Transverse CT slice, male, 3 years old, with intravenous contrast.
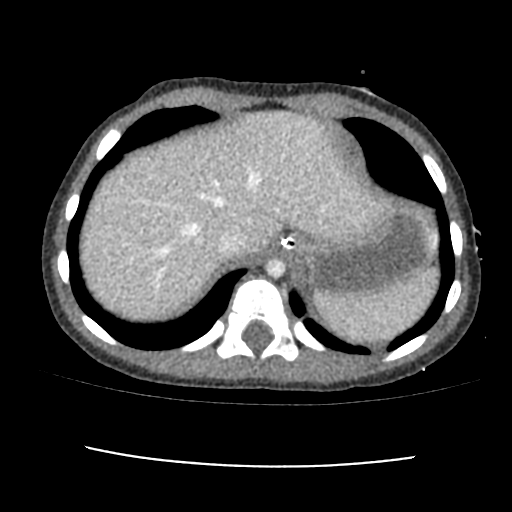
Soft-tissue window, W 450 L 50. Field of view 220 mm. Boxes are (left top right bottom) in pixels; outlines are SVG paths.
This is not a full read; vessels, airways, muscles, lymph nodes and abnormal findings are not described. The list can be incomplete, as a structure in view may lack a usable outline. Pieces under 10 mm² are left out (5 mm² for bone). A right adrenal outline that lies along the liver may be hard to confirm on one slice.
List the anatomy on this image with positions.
Spinal canal at (246 325 268 348). The right lung is at outline M185 106L204 108L216 117L181 127L126 151L97 180L77 233V265L85 291L104 312L122 322L165 324L193 310L227 274L237 270L243 273L233 284L223 312L202 335L178 347L141 349L113 337L76 300L70 282L68 230L92 171L124 133L151 112Z; about 14.5 cm² on this slice. Left lung: (290 292 305 315); outline M309 321L314 322L328 334L335 337L338 340L355 347L356 350L354 352L341 351L339 349H333L325 345L308 330L306 323Z; outline M351 118L372 120L400 136L413 149L433 181L447 215L453 251V279L443 308L422 333L397 346L393 342L426 315L440 289V224L435 207L401 195L373 177L360 142L345 125Z; about 12.0 cm² on this slice. The heart is at outline M328 122H333L342 126L350 132L358 142L361 149L363 162L361 173L352 168L335 150L330 139L328 131Z; about 1.9 cm² on this slice. The esophagus is at (276 228 308 255); about 1.2 cm² on this slice. Liver at outline M270 109L294 110L322 120L336 155L357 174L367 172L388 193L368 230L349 239L315 242L300 230L283 226L264 261L254 267H236L226 271L194 305L173 319L130 321L99 303L84 280L79 240L90 201L105 173L115 168L128 153L187 128L245 112Z; about 75.0 cm² on this slice. Spleen at outline M433 266L439 272L433 299L410 327L390 339L356 341L338 334L321 317L312 298L317 289L348 296L388 292L406 285Z; about 9.7 cm² on this slice. Stomach at outline M393 197L427 206L435 213L437 251L434 261L405 283L374 293L350 294L310 285L307 256L311 248L364 236Z; about 15.1 cm² on this slice. Skeleton at (57 251 68 282); (65 194 78 219); outline M83 316H86L95 322L107 333L115 343L111 344L104 341L92 333L84 324L82 319Z; (96 129 119 159); (183 321 224 351); outline M258 279L269 282L280 295L288 329L298 352L292 360L279 354L263 358L261 356L275 336L271 327L262 319L257 318L251 319L240 335L251 350L252 356L236 354L223 358L218 354L217 349L224 341V334L228 328V316L233 311L232 306L238 289L246 282Z; (294 322 323 350); (386 336 425 360); (423 155 446 192); (445 281 460 312); (450 222 462 255). The outer skin contour is at outline M193 77L358 86L409 113L430 132L450 160L465 192L480 269L475 312L453 347L416 373L375 387L323 393L217 390L161 385L130 377L97 361L67 334L54 315L43 276V238L52 202L79 151L106 119L158 84Z.